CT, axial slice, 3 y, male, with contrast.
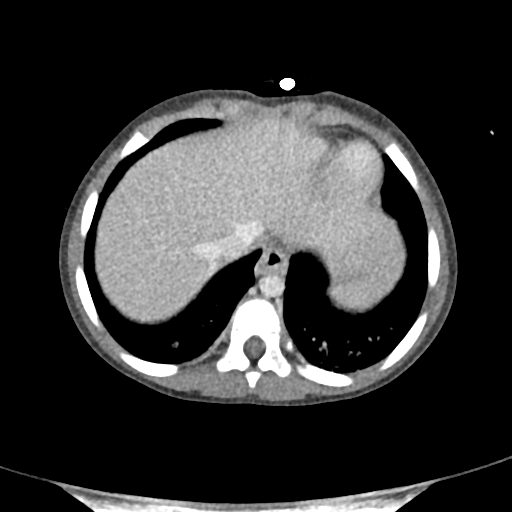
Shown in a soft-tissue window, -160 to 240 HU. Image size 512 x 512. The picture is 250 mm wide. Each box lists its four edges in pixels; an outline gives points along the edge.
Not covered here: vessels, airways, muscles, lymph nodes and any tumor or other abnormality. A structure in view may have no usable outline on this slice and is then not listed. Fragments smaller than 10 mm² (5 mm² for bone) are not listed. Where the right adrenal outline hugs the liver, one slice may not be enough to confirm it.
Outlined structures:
- Right lung: outline (188, 118) (216, 120) (220, 124) (148, 152) (130, 167) (103, 206) (94, 250) (95, 270) (103, 292) (126, 317) (141, 323) (154, 323) (182, 309) (227, 264) (255, 250) (260, 254) (254, 266) (255, 282) (214, 342) (189, 361) (157, 363) (124, 349) (104, 327) (84, 272) (84, 250) (100, 193) (113, 169) (161, 129)
- Liver: outline (245, 116) (298, 120) (318, 131) (319, 134) (306, 145) (311, 163) (343, 191) (373, 201) (396, 225) (404, 256) (397, 277) (391, 280) (380, 273) (366, 273) (332, 285) (325, 257) (310, 245) (292, 251) (273, 237) (252, 247) (252, 243) (266, 233) (259, 217) (248, 224) (238, 223) (229, 234) (191, 248) (195, 256) (205, 263) (205, 273) (197, 292) (178, 311) (158, 321) (132, 319) (106, 291) (96, 269) (100, 222) (114, 190) (133, 167) (160, 146) (215, 131) (230, 120)
- Vertebral canal: left=243, top=337, right=265, bottom=358
- Esophagus: left=257, top=246, right=287, bottom=274
- Left lung: outline (387, 159) (411, 187) (425, 221) (427, 276) (419, 310) (395, 346) (376, 361) (345, 369) (330, 358) (324, 337) (317, 346) (323, 356) (318, 361) (311, 361) (298, 347) (284, 319) (286, 280) (293, 258) (309, 258) (320, 268) (325, 279) (320, 295) (332, 309) (350, 318) (366, 316) (381, 306) (406, 273) (412, 248) (406, 241) (400, 221) (384, 205) (382, 189) with a hole (348, 349) (359, 349) (362, 354) (358, 358) (348, 357)
- Heart: outline (358, 137) (367, 140) (375, 147) (381, 161) (381, 180) (376, 191) (370, 197) (355, 195) (335, 184) (313, 163) (308, 154) (308, 144) (314, 139) (320, 138) (342, 145)
- Spleen: left=330, top=275, right=392, bottom=309
- Bone: outline (78, 270) (81, 270) (85, 278) (95, 310) (96, 321) (93, 321) (86, 312) (78, 293) (76, 284) (76, 272); left=82, top=193, right=97, bottom=232; left=123, top=133, right=146, bottom=154; outline (124, 355) (132, 356) (140, 360) (156, 364) (170, 365) (175, 368) (175, 371) (170, 375) (149, 375) (139, 371) (127, 363) (123, 358); outline (255, 299) (268, 302) (277, 315) (279, 321) (279, 350) (289, 366) (289, 371) (284, 376) (270, 369) (260, 369) (258, 362) (266, 351) (266, 343) (258, 335) (250, 336) (243, 343) (242, 350) (248, 360) (245, 369) (222, 371) (218, 367) (218, 363) (226, 354) (230, 345) (236, 312) (244, 303); left=247, top=372, right=259, bottom=385; left=287, top=342, right=291, bottom=348; left=300, top=366, right=350, bottom=385; outline (422, 316) (425, 318) (424, 324) (417, 338) (409, 349) (391, 365) (387, 367) (384, 366) (388, 357) (406, 336) (416, 321); outline (390, 145) (395, 145) (409, 163) (415, 175) (416, 182) (414, 185) (410, 182) (387, 153) (386, 150); left=428, top=232, right=439, bottom=283
- Body surface (skin): outline (216, 88) (246, 90) (262, 97) (293, 97) (322, 92) (349, 96) (384, 114) (407, 137) (431, 173) (447, 210) (455, 240) (455, 291) (445, 320) (433, 340) (391, 381) (355, 397) (312, 405) (190, 401) (167, 395) (129, 377) (99, 355) (80, 332) (66, 302) (60, 278) (60, 238) (68, 208) (82, 179) (114, 137) (144, 111) (181, 94)